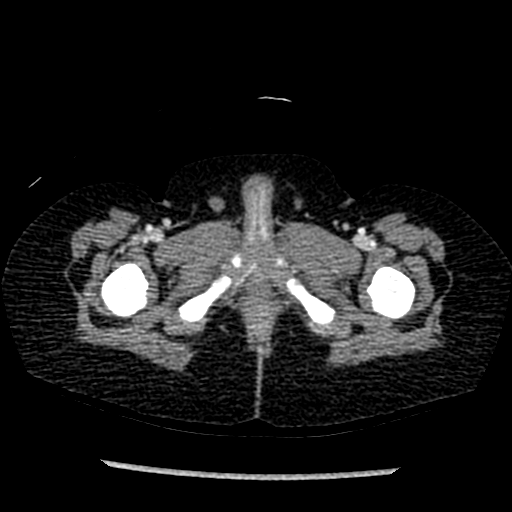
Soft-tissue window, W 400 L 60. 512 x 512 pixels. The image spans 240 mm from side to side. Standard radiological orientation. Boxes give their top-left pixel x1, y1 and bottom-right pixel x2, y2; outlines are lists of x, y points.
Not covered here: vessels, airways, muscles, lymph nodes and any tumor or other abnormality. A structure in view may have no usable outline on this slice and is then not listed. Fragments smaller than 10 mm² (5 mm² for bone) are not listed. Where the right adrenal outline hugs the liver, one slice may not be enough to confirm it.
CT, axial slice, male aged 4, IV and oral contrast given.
On this slice:
- Prostate gland: outline [251, 274, 263, 274, 271, 282, 272, 288, 267, 295, 254, 295, 247, 290, 247, 279]; area 1.1 cm²
- Upper right femur: outline [127, 263, 132, 263, 139, 268, 147, 281, 147, 293, 145, 306, 141, 310, 132, 315, 120, 317, 115, 315, 106, 304, 102, 296, 102, 286, 111, 272]; area 4.2 cm²
- Upper left femur: outline [382, 266, 391, 267, 403, 273, 413, 284, 413, 301, 408, 311, 401, 317, 389, 318, 375, 311, 372, 307, 370, 296, 366, 291, 376, 270]; area 4.2 cm²
- Remaining bones: outline [224, 276, 230, 279, 230, 283, 211, 302, 204, 314, 198, 320, 188, 321, 180, 316, 179, 309, 181, 306, 192, 298, 206, 292, 216, 281]; x1=232 y1=256 x2=240 y2=267; x1=276 y1=258 x2=284 y2=265; outline [290, 279, 295, 280, 296, 284, 302, 286, 310, 295, 323, 302, 334, 311, 333, 317, 329, 322, 321, 324, 314, 321, 311, 318, 301, 301, 290, 291, 287, 285, 287, 282]
- Body surface (skin): outline [254, 153, 292, 153, 313, 158, 354, 192, 388, 184, 435, 192, 458, 205, 493, 238, 510, 257, 510, 301, 487, 363, 469, 390, 455, 397, 372, 419, 330, 427, 284, 429, 261, 423, 212, 426, 150, 417, 66, 391, 31, 372, 19, 351, 1, 301, 1, 265, 21, 233, 42, 211, 84, 186, 125, 182, 155, 192, 178, 170, 192, 162, 215, 156]